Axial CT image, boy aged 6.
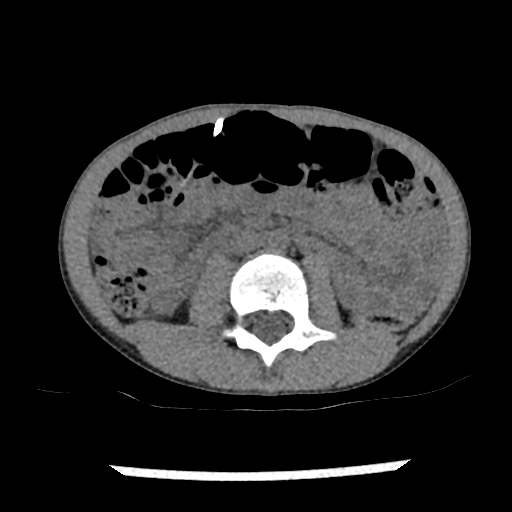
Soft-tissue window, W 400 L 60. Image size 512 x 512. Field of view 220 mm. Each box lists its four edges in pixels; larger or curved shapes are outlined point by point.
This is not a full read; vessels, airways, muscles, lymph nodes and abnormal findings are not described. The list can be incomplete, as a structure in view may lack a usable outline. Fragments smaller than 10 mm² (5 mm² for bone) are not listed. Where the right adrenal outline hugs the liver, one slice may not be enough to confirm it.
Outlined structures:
Small intestine: outline (198, 164) (230, 188) (247, 186) (263, 179) (283, 188) (303, 186) (314, 190) (323, 182) (341, 185) (366, 178) (369, 195) (379, 213) (393, 223) (442, 210) (449, 235) (449, 258) (439, 290) (419, 313) (389, 306) (346, 309) (340, 301) (326, 259) (291, 230) (267, 227) (247, 231) (213, 247) (186, 295) (167, 315) (157, 312) (152, 305) (152, 268) (117, 243) (113, 227) (91, 228) (94, 208) (99, 200) (127, 196) (133, 188) (143, 185) (155, 170) (170, 166) (185, 181); 52.8 cm². The large intestine is at outline (101, 229) (111, 229) (114, 232) (115, 244) (129, 257) (144, 264) (151, 271) (149, 305) (146, 311) (137, 317) (127, 318) (117, 314) (107, 304) (100, 291) (93, 270) (91, 237) (93, 231); outline (247, 108) (265, 109) (284, 120) (303, 125) (327, 124) (365, 130) (373, 140) (374, 156) (382, 147) (394, 147) (427, 174) (439, 191) (441, 205) (406, 219) (387, 218) (369, 188) (370, 178) (376, 170) (373, 159) (368, 172) (361, 177) (340, 183) (321, 180) (314, 188) (303, 183) (284, 186) (263, 177) (231, 186) (199, 162) (184, 179) (173, 165) (167, 164) (149, 171) (142, 184) (134, 185) (124, 195) (112, 198) (95, 196) (111, 169) (136, 145) (163, 133) (213, 122); left=349, top=308, right=413, bottom=330; 42.0 cm². The bones are at outline (264, 254) (280, 256) (296, 265) (305, 284) (308, 319) (315, 327) (334, 335) (330, 339) (315, 341) (303, 350) (286, 348) (269, 365) (259, 352) (239, 347) (236, 339) (226, 334) (239, 326) (271, 346) (294, 328) (294, 317) (284, 309) (257, 309) (240, 315) (230, 301) (231, 285) (236, 273) (247, 262). Skin surface: outline (215, 104) (310, 106) (386, 126) (428, 149) (455, 181) (465, 203) (471, 232) (465, 283) (453, 310) (437, 332) (390, 373) (356, 389) (323, 395) (252, 397) (214, 393) (181, 385) (147, 371) (109, 345) (78, 312) (64, 284) (58, 257) (60, 222) (74, 185) (90, 163) (109, 146) (180, 112).